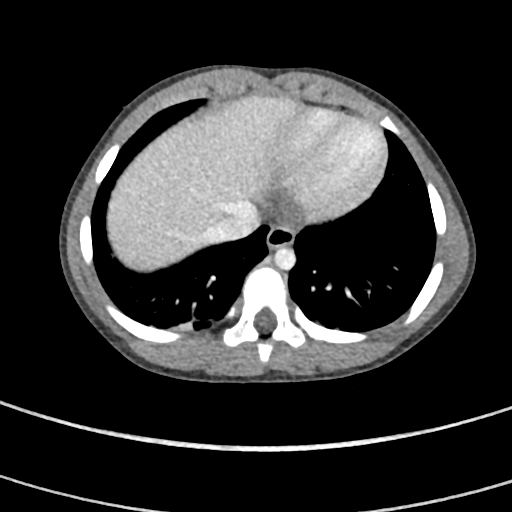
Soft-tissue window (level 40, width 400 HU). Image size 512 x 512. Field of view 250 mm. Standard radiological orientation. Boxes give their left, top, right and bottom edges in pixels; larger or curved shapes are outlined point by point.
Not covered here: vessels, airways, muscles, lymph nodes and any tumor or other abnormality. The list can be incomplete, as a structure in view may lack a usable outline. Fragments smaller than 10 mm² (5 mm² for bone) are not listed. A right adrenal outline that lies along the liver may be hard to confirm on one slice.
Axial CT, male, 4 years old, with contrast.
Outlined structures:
Right lung: outline (190, 101) (198, 103) (136, 151) (113, 180) (103, 210) (105, 253) (111, 262) (114, 260) (134, 276) (152, 276) (175, 268) (215, 246) (243, 240) (263, 227) (267, 231) (267, 251) (245, 272) (239, 291) (220, 317) (199, 317) (196, 314) (198, 301) (191, 299) (188, 318) (164, 326) (129, 315) (106, 290) (94, 260) (92, 212) (100, 187) (126, 143) (157, 114) with a hole (211, 273) (218, 277) (222, 294) (214, 283) (209, 290) (214, 295) (210, 301) (203, 293) (203, 287); 24.6 cm². Liver: outline (248, 95) (277, 96) (299, 104) (281, 128) (273, 147) (277, 181) (261, 202) (260, 223) (240, 237) (204, 245) (157, 267) (135, 269) (126, 265) (114, 249) (108, 230) (110, 198) (123, 174) (147, 146) (170, 129) (211, 105); 50.2 cm². Spinal canal at left=253, top=309, right=277, bottom=334. Esophagus at left=267, top=226, right=294, bottom=248; 1.2 cm². The heart is at outline (306, 106) (373, 122) (380, 129) (387, 149) (383, 173) (372, 191) (351, 209) (314, 222) (306, 220) (300, 213) (280, 177) (275, 160) (276, 143) (284, 126); 23.1 cm². Left lung: outline (388, 133) (405, 147) (423, 181) (435, 231) (433, 256) (423, 284) (406, 309) (376, 327) (344, 329) (332, 321) (321, 321) (315, 316) (310, 318) (292, 296) (290, 273) (298, 263) (296, 238) (307, 228) (318, 230) (350, 217) (372, 198) (386, 177) (390, 159) with a hole (359, 274) (374, 284) (370, 302) (361, 289) (367, 285) with a hole (329, 279) (334, 288) (325, 292) (321, 287) with a hole (345, 283) (366, 309) (365, 313) (345, 298); 37.4 cm². Bones at left=80, top=216, right=91, bottom=262; left=95, top=145, right=118, bottom=182; outline (108, 307) (113, 308) (140, 324) (159, 330) (171, 332) (176, 334) (178, 337) (168, 342) (154, 342) (145, 340) (133, 334) (117, 322) (109, 312); outline (264, 267) (271, 268) (281, 278) (289, 321) (301, 331) (304, 338) (304, 341) (296, 347) (285, 340) (277, 340) (273, 337) (273, 332) (277, 327) (277, 318) (268, 305) (264, 305) (254, 315) (252, 325) (257, 332) (256, 339) (253, 341) (246, 340) (234, 346) (230, 346) (224, 341) (226, 330) (232, 328) (242, 315) (245, 303) (243, 293) (248, 278) (255, 271); left=258, top=344, right=271, bottom=361; outline (296, 308) (298, 308) (309, 321) (319, 326) (330, 330) (357, 333) (363, 335) (364, 337) (358, 341) (344, 343) (329, 342) (325, 340) (316, 339) (312, 337) (297, 321) (295, 316); left=380, top=117, right=397, bottom=132; outline (438, 263) (440, 263) (442, 266) (442, 275) (436, 290) (421, 312) (413, 320) (407, 323) (406, 321) (414, 302) (433, 268); outline (429, 184) (431, 184) (436, 190) (444, 208) (446, 226) (443, 233) (439, 233) (436, 229) (428, 192). Skin surface at outline (223, 64) (308, 66) (351, 78) (398, 107) (445, 166) (471, 223) (475, 242) (473, 273) (450, 313) (429, 334) (391, 361) (363, 373) (326, 381) (233, 384) (174, 379) (150, 372) (127, 359) (92, 325) (75, 300) (60, 259) (60, 224) (70, 189) (88, 156) (121, 110) (143, 91) (180, 72).